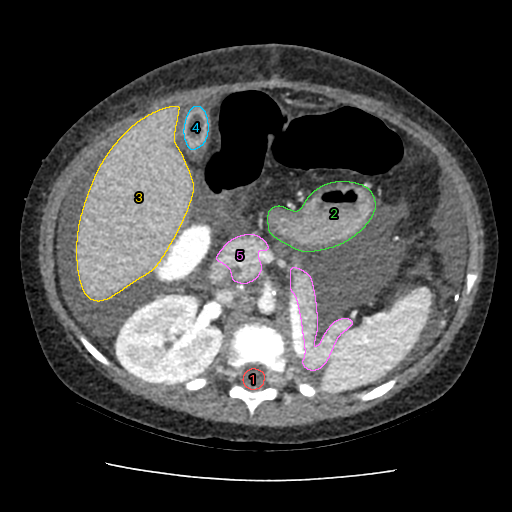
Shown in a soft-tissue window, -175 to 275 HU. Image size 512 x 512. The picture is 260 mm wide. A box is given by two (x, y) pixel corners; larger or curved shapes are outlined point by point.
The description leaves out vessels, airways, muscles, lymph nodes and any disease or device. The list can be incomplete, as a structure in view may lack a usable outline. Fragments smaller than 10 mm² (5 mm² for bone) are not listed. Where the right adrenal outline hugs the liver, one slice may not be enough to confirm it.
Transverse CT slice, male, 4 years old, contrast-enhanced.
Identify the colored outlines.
1: vertebral canal
2: stomach
3: liver
4: gallbladder
5: pancreas
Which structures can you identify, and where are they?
Vertebral canal: (242, 368)-(264, 389)
Liver: outline (169, 106) (179, 107) (174, 141) (193, 182) (187, 211) (167, 250) (151, 271) (107, 299) (90, 299) (79, 280) (76, 241) (80, 215) (94, 176) (109, 150) (132, 125); area 38.5 cm²
Gallbladder: (183, 106)-(208, 149); area 2.3 cm²
Spleen: outline (422, 285) (431, 292) (431, 305) (425, 325) (408, 354) (373, 381) (336, 393) (323, 391) (320, 387) (322, 375) (340, 337) (368, 316) (384, 310); area 15.8 cm²
Stomach: outline (335, 181) (362, 184) (374, 197) (375, 209) (371, 218) (354, 236) (333, 247) (301, 251) (269, 232) (267, 215) (272, 207) (279, 205) (296, 211) (314, 190); area 13.5 cm²
Pancreas: (216, 234)-(268, 283); outline (292, 267) (306, 272) (312, 281) (317, 312) (315, 346) (320, 342) (324, 333) (334, 321) (341, 318) (348, 318) (352, 321) (352, 324) (337, 338) (326, 362) (315, 370) (307, 369) (302, 363) (305, 349) (299, 309) (296, 298) (290, 289) (290, 269); area 10.9 cm²
Duodenum: (208, 261)-(230, 286); area 1.2 cm²
Small bowel: outline (192, 222) (204, 222) (210, 227) (209, 247) (203, 260) (185, 277) (165, 283) (156, 280) (153, 277) (154, 270) (163, 260) (180, 231); area 5.4 cm²
Large bowel: outline (244, 87) (267, 90) (295, 114) (320, 112) (344, 103) (368, 110) (402, 134) (405, 159) (389, 174) (369, 178) (348, 171) (294, 171) (274, 164) (269, 158) (262, 176) (251, 187) (231, 197) (212, 197) (204, 188) (201, 173) (205, 155) (216, 140) (214, 128) (220, 95); area 36.6 cm²
Right kidney: outline (171, 294) (192, 295) (198, 301) (199, 321) (207, 326) (216, 326) (222, 334) (222, 342) (211, 363) (196, 376) (178, 383) (151, 383) (121, 365) (116, 356) (115, 341) (121, 326) (134, 312) (160, 296); area 18.3 cm²
Bone: outline (82, 338) (94, 347) (105, 358) (107, 363) (104, 363) (97, 359) (84, 345) (81, 339); (186, 378)-(205, 390); (229, 324)-(285, 371); outline (234, 386) (239, 386) (253, 393) (267, 388) (273, 388) (276, 391) (276, 394) (272, 399) (265, 399) (261, 401) (254, 408) (253, 412) (251, 412) (247, 404) (242, 399) (238, 397) (233, 398) (230, 395) (230, 390); (299, 384)-(315, 396); (361, 380)-(394, 400); (467, 274)-(476, 291)
Body surface (skin): outline (251, 44) (314, 48) (362, 64) (396, 82) (436, 112) (460, 136) (481, 169) (491, 199) (497, 231) (493, 289) (481, 332) (462, 372) (444, 394) (428, 405) (345, 437) (292, 445) (194, 439) (116, 415) (80, 397) (59, 379) (44, 355) (26, 300) (20, 264) (24, 206) (40, 165) (63, 134) (103, 99) (160, 66) (209, 50)